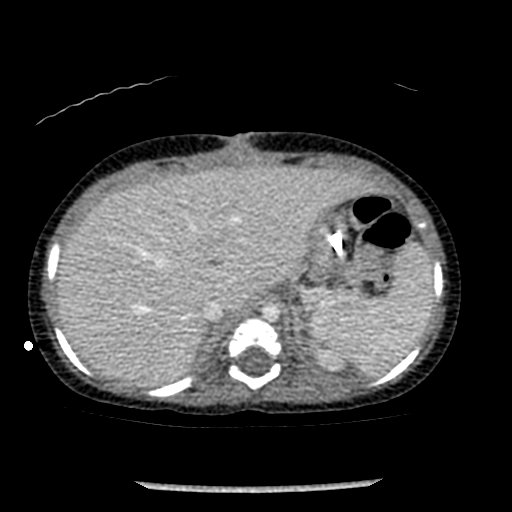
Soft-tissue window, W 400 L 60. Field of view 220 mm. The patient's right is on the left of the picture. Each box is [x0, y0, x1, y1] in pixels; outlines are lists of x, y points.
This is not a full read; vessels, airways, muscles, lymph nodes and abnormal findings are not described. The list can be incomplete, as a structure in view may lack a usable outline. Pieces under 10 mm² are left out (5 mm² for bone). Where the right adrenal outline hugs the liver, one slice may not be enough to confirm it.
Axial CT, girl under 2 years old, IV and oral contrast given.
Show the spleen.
Outline 412,242 422,244 431,269 432,299 427,322 414,346 391,369 383,374 364,373 346,357 311,335 307,329 308,319 313,313 331,306 372,301 387,294 395,283 398,253.
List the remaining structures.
Spinal canal: [239, 346, 271, 377]
Liver: outline 246,166 347,170 376,180 390,192 361,194 325,209 311,225 298,267 285,279 265,287 239,315 231,315 214,299 205,300 199,308 205,335 195,359 179,378 162,384 142,385 121,383 96,374 68,343 57,310 58,269 64,246 76,222 117,190 194,171
Stomach: outline 338,204 341,204 345,209 352,236 347,263 342,273 333,281 311,283 304,279 301,268 310,242 312,228 324,212
Small intestine: outline 393,211 402,212 409,218 414,228 415,238 403,245 393,256 388,256 383,260 373,281 362,286 351,286 344,280 343,275 348,267 358,235 368,226
Large intestine: [350, 194, 394, 230]; [374, 259, 393, 292]
Left adrenal gland: [290, 304, 306, 348]
Left kidney: outline 302,336 313,338 340,355 346,362 345,368 339,372 331,372 317,366 306,355 301,344 300,339
Bones: [48, 244, 59, 278]; outline 56,329 58,329 62,333 79,362 89,373 86,373 81,370 70,360 64,352 58,340 56,335; [149, 377, 191, 396]; [229, 319, 280, 356]; [229, 364, 279, 388]; outline 416,349 417,354 402,371 386,381 375,384; [434, 263, 442, 295]
Skin surface: outline 266,130 324,134 367,148 409,175 436,204 453,238 461,289 453,335 432,371 412,389 391,400 330,413 190,416 107,405 70,389 36,349 27,305 28,275 34,248 57,205 92,167 131,144 177,134 233,134